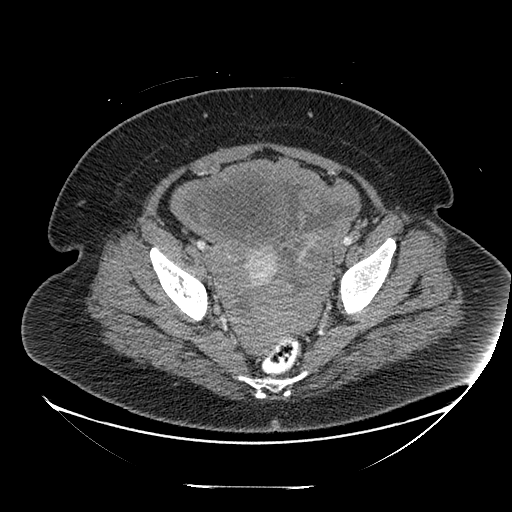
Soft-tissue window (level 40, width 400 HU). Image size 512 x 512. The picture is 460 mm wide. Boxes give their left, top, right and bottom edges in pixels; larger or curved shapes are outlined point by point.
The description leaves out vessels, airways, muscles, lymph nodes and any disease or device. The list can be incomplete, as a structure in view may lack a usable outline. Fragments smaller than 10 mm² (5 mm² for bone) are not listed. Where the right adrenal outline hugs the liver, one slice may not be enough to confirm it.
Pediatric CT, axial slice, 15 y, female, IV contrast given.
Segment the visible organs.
Bladder: outline (253, 168) (277, 174) (284, 191) (286, 210) (282, 225) (273, 236) (259, 242) (245, 243) (236, 241) (199, 220) (195, 212) (194, 192) (198, 187) (223, 182) (237, 172). The rectum is at outline (290, 336) (297, 340) (300, 347) (298, 356) (293, 365) (284, 373) (268, 373) (263, 371) (261, 369) (261, 363) (264, 358) (282, 338). Uterus with cervix: outline (264, 243) (272, 243) (278, 249) (280, 256) (278, 269) (274, 277) (269, 282) (261, 286) (253, 286) (249, 284) (246, 278) (245, 259) (251, 247) (257, 244). The bone is at outline (154, 247) (167, 259) (197, 279) (204, 286) (207, 307) (204, 315) (200, 319) (196, 320) (181, 310) (162, 287) (150, 258) (150, 251); outline (305, 371) (306, 374) (302, 378) (291, 383) (288, 383) (279, 389) (279, 385) (277, 383) (266, 383) (259, 389) (260, 392) (265, 395) (261, 398) (257, 397) (256, 394) (258, 390) (254, 386) (239, 378) (239, 376) (243, 376) (253, 381) (265, 379) (286, 380) (292, 379); left=284, top=391, right=290, bottom=395; outline (388, 238) (394, 241) (395, 249) (390, 260) (388, 272) (381, 286) (370, 302) (361, 310) (352, 313) (347, 312) (340, 291) (343, 275) (352, 266) (377, 250). Body surface (skin) at outline (278, 85) (324, 90) (364, 103) (410, 131) (440, 164) (453, 192) (452, 202) (442, 212) (444, 219) (493, 254) (511, 275) (500, 332) (492, 355) (477, 379) (463, 391) (443, 393) (346, 429) (259, 439) (268, 436) (207, 435) (137, 417) (88, 395) (36, 363) (23, 345) (22, 316) (36, 289) (73, 260) (71, 253) (59, 251) (51, 245) (47, 230) (59, 192) (87, 149) (116, 125) (157, 104) (207, 90).